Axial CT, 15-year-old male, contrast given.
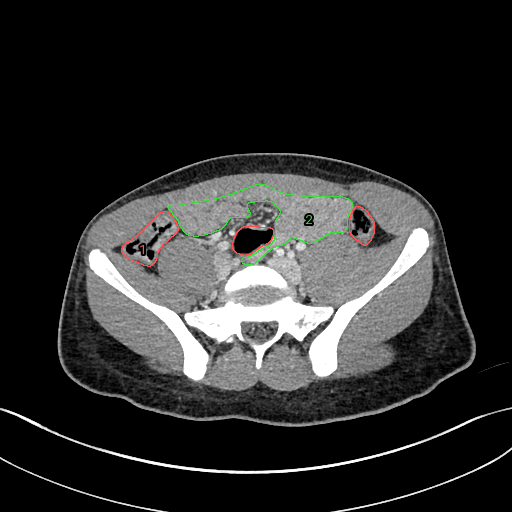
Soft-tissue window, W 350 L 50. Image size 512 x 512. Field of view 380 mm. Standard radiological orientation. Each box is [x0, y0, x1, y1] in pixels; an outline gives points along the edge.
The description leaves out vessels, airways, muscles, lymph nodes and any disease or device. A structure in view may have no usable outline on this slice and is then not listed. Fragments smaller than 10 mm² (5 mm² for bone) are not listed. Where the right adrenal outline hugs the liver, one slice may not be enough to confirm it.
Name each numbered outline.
1: large intestine
2: small intestine
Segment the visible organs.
Small intestine: outline 255,184 265,184 293,195 348,198 352,206 347,227 343,232 331,232 311,243 291,237 284,244 273,247 255,263 244,264 241,261 243,257 255,253 274,239 275,220 280,211 272,202 249,202 248,216 231,217 221,229 198,236 186,234 167,207 217,198
Large intestine: outline 162,211 167,211 173,217 178,230 159,249 155,262 152,265 147,266 126,257 121,251 122,246 140,232; [232, 225, 274, 255]; [349, 206, 374, 245]
Bones: outline 95,249 106,256 120,275 142,297 177,314 207,354 206,369 201,378 193,379 184,373 184,354 181,344 168,326 153,312 108,283 90,267 89,254; outline 287,296 305,306 331,307 333,311 301,340 284,332 264,350 261,365 258,368 254,346 261,345 275,336 278,330 276,320 244,320 240,323 243,339 234,333 230,336 230,341 225,339 219,341 198,327 190,325 184,317 187,313 223,307 229,301 244,306 264,306; outline 254,265 269,267 276,271 286,282 286,287 280,288 272,285 258,283 254,285 250,284 246,287 236,289 230,292 226,291 225,286 228,280 236,272 248,266; outline 417,228 423,229 428,235 428,245 424,253 401,275 374,294 351,317 338,340 336,368 324,376 316,374 312,368 309,354 312,342 329,325 339,307 363,295 384,277 399,257 410,235
Skin surface: outline 259,152 308,154 357,164 406,184 429,203 443,231 457,291 475,342 475,354 467,367 424,395 386,411 304,426 272,425 247,419 197,421 174,417 86,389 65,372 58,354 60,312 74,254 89,222 121,196 169,172 210,158